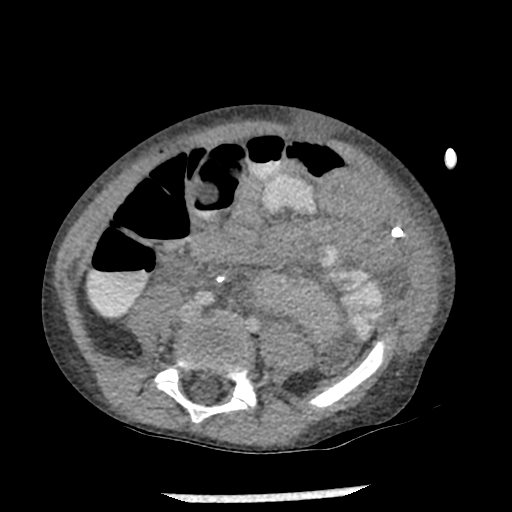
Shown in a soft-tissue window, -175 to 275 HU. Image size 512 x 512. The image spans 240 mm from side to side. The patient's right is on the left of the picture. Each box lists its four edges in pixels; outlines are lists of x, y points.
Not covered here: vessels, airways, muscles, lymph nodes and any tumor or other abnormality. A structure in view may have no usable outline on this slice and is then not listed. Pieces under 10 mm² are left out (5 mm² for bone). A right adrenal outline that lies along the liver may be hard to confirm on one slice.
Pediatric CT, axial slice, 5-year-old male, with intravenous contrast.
On this slice:
Small intestine: outline (254, 134) (302, 138) (332, 148) (392, 197) (407, 217) (414, 235) (416, 263) (406, 298) (380, 319) (351, 362) (332, 374) (325, 374) (320, 369) (317, 356) (320, 350) (329, 349) (340, 341) (346, 323) (344, 313) (333, 292) (302, 266) (293, 263) (258, 265) (196, 261) (185, 280) (176, 286) (162, 283) (155, 274) (164, 254) (187, 250) (194, 234) (195, 220) (212, 224) (227, 217) (240, 193) (247, 170) (245, 142)
Large intestine: outline (226, 141) (239, 143) (246, 154) (241, 184) (227, 212) (215, 221) (193, 217) (192, 235) (186, 243) (170, 251) (160, 249) (155, 269) (125, 314) (113, 319) (96, 314) (86, 298) (88, 262) (100, 232) (123, 198) (150, 170) (170, 156) (196, 146); left=212, top=268, right=237, bottom=285; outline (259, 271) (298, 275) (329, 291) (336, 300) (343, 318) (343, 328) (338, 339) (332, 345) (320, 348) (294, 320) (254, 309) (244, 296) (244, 283) (250, 275)
Bones: outline (170, 368) (177, 371) (177, 388) (183, 397) (193, 404) (210, 408) (223, 405) (231, 400) (236, 381) (229, 374) (245, 370) (245, 377) (249, 381) (255, 395) (255, 404) (253, 406) (248, 405) (243, 409) (214, 413) (195, 422) (192, 420) (186, 407) (157, 386) (155, 381) (156, 376) (160, 372); outline (378, 342) (381, 342) (383, 344) (382, 360) (377, 368) (369, 376) (329, 405) (319, 407) (310, 402) (315, 397) (344, 379) (356, 369) (368, 356)
Skin surface: outline (246, 104) (311, 110) (345, 122) (378, 141) (411, 171) (429, 195) (447, 231) (454, 258) (455, 287) (449, 315) (415, 390) (403, 408) (381, 423) (292, 452) (224, 451) (149, 435) (124, 425) (91, 403) (67, 379) (52, 355) (42, 321) (42, 285) (51, 246) (64, 219) (87, 188) (122, 155) (162, 129) (202, 112)